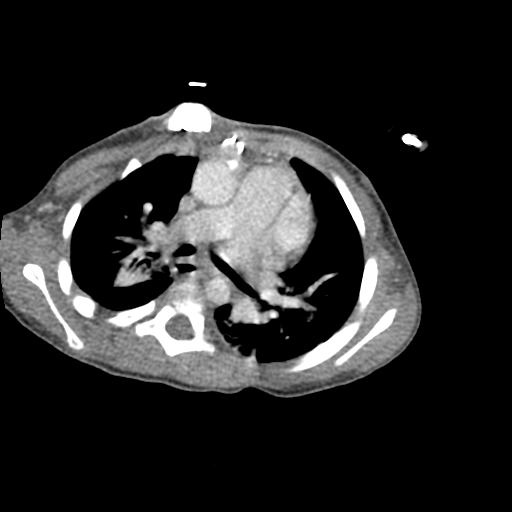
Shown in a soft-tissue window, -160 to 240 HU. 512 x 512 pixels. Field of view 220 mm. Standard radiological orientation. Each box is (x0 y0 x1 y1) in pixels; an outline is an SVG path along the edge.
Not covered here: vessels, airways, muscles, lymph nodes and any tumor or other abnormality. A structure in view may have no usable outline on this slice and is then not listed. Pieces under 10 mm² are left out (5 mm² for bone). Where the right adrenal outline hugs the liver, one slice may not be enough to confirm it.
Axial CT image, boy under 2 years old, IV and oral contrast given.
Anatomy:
| Structure | Location |
|---|---|
| Spinal canal | (167 315 191 339) |
| Right lung | outline M165 154L196 159L189 189L179 199L175 213L167 222H148L147 215L152 205L148 202L143 205L141 237L134 241V249L121 261L114 282L130 286L148 280L154 272H166L170 283L160 294L141 305L110 309L96 301L74 279L70 257L74 227L83 208L94 197Z; about 19.1 cm² on this slice |
| Left lung | outline M294 159L321 173L339 193L359 235L363 258L361 281L349 315L326 339L288 359L259 361L252 352L244 353L226 338L214 315L220 306L227 305L230 309L228 319L233 324H265L278 315V308L305 307L306 299L319 285L320 282L316 281L304 291L296 292L282 277V273L297 264L308 250L318 224L311 194L292 165Z; about 20.8 cm² on this slice |
| Heart | outline M224 157L280 163L294 172L311 204L313 226L305 249L289 266L277 270L247 269L212 247L176 239L173 230L176 213L183 197L192 189L198 164Z; about 22.5 cm² on this slice |
| Esophagus | (172 262 198 277) |
| Skeleton | outline M27 264H35L40 267L43 273L45 286L52 303L62 319L81 342V347L76 348L70 345L66 330L51 308L46 296L36 284L29 280L23 274V268Z; (58 260 71 293); (63 203 80 237); (73 296 94 316); (109 301 154 326); (124 159 140 174); outline M188 298L199 304L201 307L199 312L203 317L202 338L213 348L212 351L192 350L169 355L154 335H138L136 333L137 325L152 320L165 306L174 309L176 307L175 302H182Z with a hole M177 311L182 312L189 317L195 332V337L192 340H175L165 331V323Z; outline M356 322H358L359 324L355 333L334 354L311 367L293 370L308 353L320 344L327 341L346 326Z; outline M336 176L345 184L360 211L364 223L363 234L360 232L336 184L334 178Z; outline M390 309L395 310L391 323L385 329L364 343L346 360L340 364H337L336 361L366 336L381 317Z; outline M371 258L375 260L377 268L376 284L369 301L365 307L361 309L360 289L366 263Z |
| Outer skin contour | outline M175 106H198L230 120L302 132L337 151L364 174L389 217L419 293V322L400 353L362 377L302 395L280 396L254 386L224 391H192L158 381L113 375L61 351L15 317L6 305L0 270V241L5 217L33 199L70 157Z |